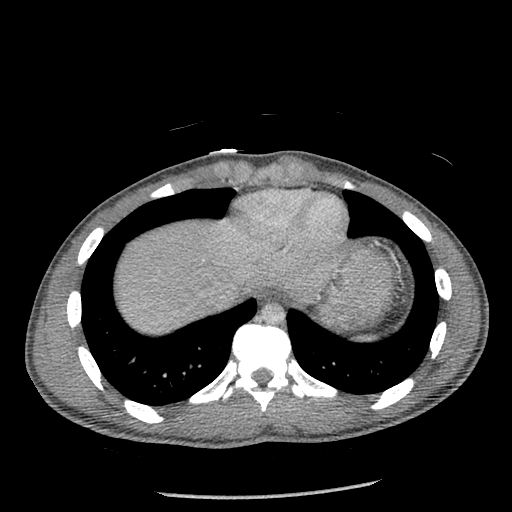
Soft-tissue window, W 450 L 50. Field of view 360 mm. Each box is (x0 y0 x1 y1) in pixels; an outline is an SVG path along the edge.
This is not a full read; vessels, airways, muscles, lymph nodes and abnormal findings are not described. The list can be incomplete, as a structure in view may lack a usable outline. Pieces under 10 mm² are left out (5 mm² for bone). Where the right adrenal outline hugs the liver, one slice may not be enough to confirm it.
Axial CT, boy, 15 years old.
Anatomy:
| Organ or tissue | Where |
|---|---|
| Spinal canal | outline M260 369H266L271 373L269 381L265 384L258 383L252 377V374Z |
| Right lung | outline M213 188L234 191L221 217L175 219L150 227L124 243L111 276L113 306L131 331L149 339L169 336L251 299L255 302V312L233 332L223 368L206 385L184 399L161 405L136 401L106 378L90 350L82 325V281L86 267L102 239L139 207L187 190Z |
| Left lung | outline M346 190L362 194L386 208L422 242L431 263L437 293L435 324L425 354L406 377L372 393L345 391L311 375L298 362L288 331L287 316L295 310L342 340L353 344H375L397 334L412 311L416 280L410 261L391 237L372 234L352 237L348 234L350 212L344 198Z |
| Heart | outline M290 185L324 186L342 196L348 212V224L345 236L338 244L315 254L286 251L243 230L230 217V204L241 192L257 187Z |
| Esophagus | outline M264 289L273 290L276 293V296L272 300L260 304L257 300V296L259 292Z |
| Liver | outline M183 220L224 222L266 246L298 257L333 252L342 255L331 276L309 299L297 300L275 286H264L235 305L167 333H141L130 326L117 309L113 293L116 266L124 249L134 239L158 227Z |
| Spleen | outline M364 333L375 334L378 336L379 339L374 341H355L350 339L352 336Z |
| Stomach | outline M361 246L376 248L388 257L395 274L393 294L390 305L379 322L356 332L340 331L324 324L316 316L314 309L347 258Z |
| Skeleton | outline M73 292H76L80 297L81 315L79 321L72 326L68 322L67 304L68 298Z; outline M97 228H99L102 231V236L99 242L91 254L82 262H79L78 253L80 248L87 237Z; outline M80 348H84L87 350L95 361L99 369V381L101 385L100 388L90 379L86 373L78 355V350Z; outline M128 400L150 407L161 418V420L154 423H149L142 421L131 415L126 409L125 404Z; (153 184 173 197); outline M247 324L273 326L282 330L290 345L286 361H295L309 376L332 387L334 394L330 397L299 396L292 389L296 381L287 372L284 375L287 383L271 389L273 396L263 410L249 391L236 385L240 377L237 373L227 385L231 392L226 397L192 402L193 395L213 382L231 361L238 363L232 348L234 337L237 331Z with a hole M260 367L269 369L273 374L268 383L270 389L266 392L253 389L256 384L251 374Z; outline M405 380H410L412 382V386L403 397L386 407L380 409H375L373 407L386 390Z; outline M406 212H409L415 216L428 229L431 235V238L429 240L423 239L408 226L404 221L403 217Z; outline M441 323L445 324V335L439 351L435 356H433L430 347V341L435 329Z; outline M438 270H443L449 277L451 284V294L448 298L443 297L438 292L435 279V274Z |
| Outer skin contour | outline M226 149L248 154L298 150L339 160L406 192L447 225L475 263L489 308L487 337L481 355L467 378L450 395L417 417L360 437L326 443L266 441L226 449L109 437L67 419L47 403L30 376L24 350L38 288L64 240L89 212L131 184L164 168Z |